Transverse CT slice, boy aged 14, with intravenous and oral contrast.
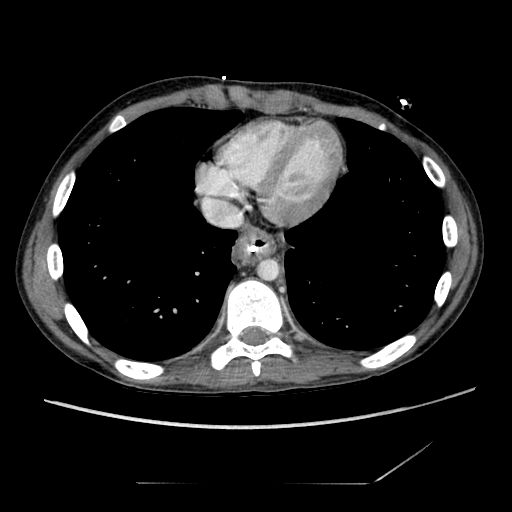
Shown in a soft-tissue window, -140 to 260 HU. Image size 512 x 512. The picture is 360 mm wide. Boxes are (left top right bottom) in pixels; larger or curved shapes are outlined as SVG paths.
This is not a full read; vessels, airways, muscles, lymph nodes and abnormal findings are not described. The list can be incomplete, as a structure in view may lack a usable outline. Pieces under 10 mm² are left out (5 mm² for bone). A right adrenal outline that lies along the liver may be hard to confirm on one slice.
Outlined structures:
| Organ or tissue | Where |
|---|---|
| Spinal canal | outline M248 327H260L264 331V340L258 344H251L245 342L242 339V334L243 331Z |
| Right lung | outline M167 108L216 112L237 110L241 114L240 119L213 140L194 163L191 190V204L207 224L235 232L229 251V261L235 272L223 292L215 320L194 345L164 359H135L101 343L72 302L64 280V256L58 226L78 173L88 157L115 132L145 114Z with a hole M173 306L178 309L176 316L171 312Z with a hole M155 307L161 308L157 314L151 312Z |
| Left lung | outline M340 118L370 126L404 144L435 187L441 203L443 266L433 288L428 311L406 333L366 349L335 347L317 339L298 320L288 298L286 253L296 247L287 241L286 233L317 214L339 181L351 171L348 166V140L338 124Z with a hole M399 303L407 305L394 313L393 309Z |
| Heart | outline M269 118L290 126L324 119L333 127L341 144V165L330 194L314 212L292 226H280L269 221L260 211L251 188L244 195L246 204L228 197L195 193L198 165L202 162L213 164L216 151L239 128Z |
| Esophagus | outline M250 226L265 230L277 242L274 251L269 256L251 266L240 262L236 259L234 254V247L238 234L242 230Z |
| Skeleton | outline M54 244L59 248L62 258V272L56 278H53L50 275L47 266V252L49 247Z; outline M71 171L74 174V180L71 190L65 204L55 215L53 212V205L59 182L62 179L63 175Z; outline M67 304L71 305L81 318L87 330V343L80 338L68 322L64 311L65 306Z; (108 116 125 131); outline M119 360L153 364L159 366L162 369V371L161 373L152 378L136 379L127 376L118 370L115 365L116 362Z; outline M249 280L259 282L273 292L279 304L282 322L275 332L257 325L245 327L237 338L245 344L257 346L277 337L289 347L291 352L289 356L268 353L261 357L258 360L260 371L257 375L251 367L254 360L244 355L233 357L221 369H216L212 365L214 352L232 337L227 326L228 297L235 287Z; outline M406 336H413L415 338V341L408 350L395 359L382 366L374 368L366 367L362 363L364 359Z; (377 123 382 128); outline M425 158H429L438 164L444 176L443 185H437L428 176L424 168Z; outline M447 272L451 276V283L445 299L439 305L435 299L436 286L441 277Z; outline M448 216L453 219L457 229V240L454 245L450 246L444 242L442 231L444 219Z |
| Outer skin contour | outline M180 76H212L253 83L308 82L351 90L398 107L410 122L445 151L466 179L477 202L483 229V260L477 283L464 309L422 355L387 375L341 387L292 389L276 393L171 395L132 389L108 381L68 358L46 338L20 297L15 265L24 226L48 173L74 136L110 102L139 86Z |